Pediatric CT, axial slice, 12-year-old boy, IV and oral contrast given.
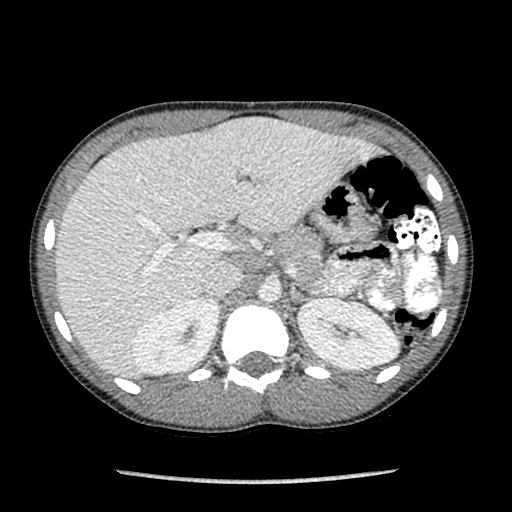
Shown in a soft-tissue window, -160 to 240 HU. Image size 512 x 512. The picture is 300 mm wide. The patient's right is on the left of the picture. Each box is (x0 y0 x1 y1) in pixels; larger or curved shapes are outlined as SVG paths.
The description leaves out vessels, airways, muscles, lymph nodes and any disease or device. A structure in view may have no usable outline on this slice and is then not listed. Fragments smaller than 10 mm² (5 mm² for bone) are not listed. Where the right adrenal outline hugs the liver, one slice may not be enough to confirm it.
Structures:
- Vertebral canal: (244 351 270 375)
- Liver: outline M244 116L278 118L327 134L371 142L383 149L348 169L300 221L286 229L268 233L233 223L228 232L241 247L229 256L242 272L237 287L225 297L198 294L149 315L137 327L129 343L131 358L142 377L126 379L113 375L98 365L80 345L58 300L56 241L72 196L101 159L125 144L200 132Z
- Stomach: outline M341 181L347 183L361 203L377 216V231L372 239L338 244L329 240L311 220L310 215L316 205L335 184Z
- Pancreas: (274 226 323 292)
- Small bowel: outline M378 240L389 242L398 254L420 250L435 258L441 291L434 308L418 311L398 303L381 311L359 296L315 290L325 253L351 244Z
- Large bowel: outline M385 153L401 157L421 182L437 218L442 242L438 250L429 252L417 246L408 247L402 252L395 250L378 213L349 183L348 175L356 166Z; (391 305 436 348)
- Right kidney: outline M200 297L214 301L218 308L217 328L206 354L182 371L146 375L138 366L131 350V344L140 329L155 316Z
- Left kidney: outline M312 299L348 300L369 308L396 336L400 345L398 354L379 365L355 371H343L328 363L311 349L298 327V310Z
- Bone: (44 222 54 248); (55 313 70 339); (116 378 138 393); (190 369 209 380); outline M242 306L264 307L278 315L287 334V348L282 355H271L263 351L253 350L234 361H229L226 358L222 348L226 323L232 312Z; outline M232 368L256 379L276 370L279 372V376L275 381L269 383L262 391H256L249 386L239 385L230 379L228 375Z; (306 366 328 378); (377 366 398 381); (428 176 441 199); (432 311 445 334); (448 237 457 262)
- Body surface (skin): outline M179 100H326L360 104L391 116L409 129L450 176L467 214L473 246V274L465 315L452 344L436 366L381 413L334 429L264 425L225 435H206L151 427L120 415L99 400L70 374L55 354L36 313L30 285V235L42 194L65 157L99 125L133 108Z